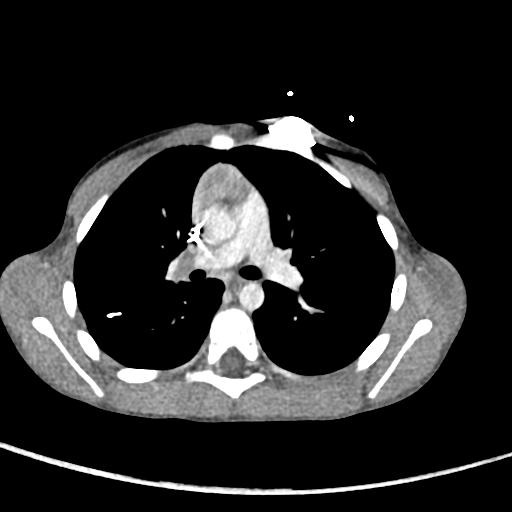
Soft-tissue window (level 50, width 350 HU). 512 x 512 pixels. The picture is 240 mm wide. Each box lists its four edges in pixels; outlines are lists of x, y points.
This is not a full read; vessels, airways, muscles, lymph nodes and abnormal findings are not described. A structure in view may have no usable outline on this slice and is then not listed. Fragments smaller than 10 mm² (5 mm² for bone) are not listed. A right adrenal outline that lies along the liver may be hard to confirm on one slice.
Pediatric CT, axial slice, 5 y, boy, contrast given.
Anatomy:
| Organ or tissue | Where |
|---|---|
| Spinal canal | outline (230, 348) (235, 348) (238, 350) (245, 360) (247, 368) (245, 374) (242, 377) (225, 376) (222, 375) (220, 372) (220, 359) (222, 355) |
| Right lung | outline (183, 146) (201, 146) (218, 152) (250, 146) (253, 149) (253, 174) (250, 178) (235, 163) (218, 159) (197, 177) (189, 203) (185, 245) (167, 263) (163, 280) (175, 286) (217, 280) (223, 285) (219, 303) (201, 342) (187, 360) (170, 367) (133, 367) (111, 355) (94, 338) (78, 302) (74, 276) (76, 257) (100, 213) (122, 185) (150, 159) with a hole (162, 204) (168, 213) (168, 226) (159, 213) with a hole (113, 309) (122, 314) (107, 318) (104, 314) with a hole (173, 313) (186, 317) (171, 327) (169, 322) |
| Left lung | outline (243, 146) (288, 152) (319, 167) (369, 209) (389, 248) (393, 275) (383, 320) (363, 349) (336, 369) (300, 373) (284, 367) (266, 352) (256, 332) (254, 313) (266, 301) (264, 285) (267, 282) (286, 288) (299, 308) (310, 316) (325, 314) (326, 310) (311, 305) (302, 294) (306, 278) (297, 263) (300, 258) (294, 249) (296, 226) (282, 199) (276, 176) (272, 177) (273, 184) (285, 222) (289, 224) (288, 244) (285, 246) (276, 239) (274, 216) (266, 197) (238, 165) (238, 150) |
| Thymus | outline (218, 163) (233, 166) (248, 182) (249, 186) (247, 192) (238, 199) (215, 198) (206, 201) (201, 207) (199, 207) (198, 189) (200, 181) (205, 172) |
| Esophagus | left=229, top=277, right=244, bottom=291 |
| Bones | outline (36, 317) (44, 317) (51, 324) (55, 334) (66, 351) (101, 390) (101, 396) (99, 396) (77, 372) (53, 340) (38, 331) (33, 326) (32, 321); left=62, top=281, right=76, bottom=316; outline (103, 196) (107, 197) (103, 205) (86, 233) (78, 241) (76, 239) (76, 236) (81, 221) (90, 209); left=77, top=330, right=98, bottom=359; outline (127, 368) (154, 370) (156, 374) (149, 381) (136, 383) (127, 382) (118, 377) (118, 372); outline (206, 370) (210, 370) (215, 375) (220, 377) (233, 379) (243, 379) (255, 373) (261, 374) (264, 376) (264, 378) (261, 381) (243, 390) (236, 398) (234, 398) (206, 381) (191, 380) (187, 377) (188, 374) (193, 374) (196, 372) (202, 372); outline (232, 308) (241, 310) (248, 317) (253, 330) (255, 344) (257, 346) (257, 355) (254, 360) (249, 360) (235, 345) (231, 345) (215, 362) (209, 363) (208, 354) (211, 343) (210, 331) (212, 323) (220, 312); left=211, top=135, right=233, bottom=148; outline (320, 163) (329, 166) (346, 177) (349, 181) (349, 186) (346, 186) (341, 183); outline (382, 334) (389, 335) (388, 342) (383, 351) (366, 368) (358, 369) (358, 362) (363, 352) (378, 336); outline (421, 319) (428, 319) (431, 322) (432, 326) (429, 331) (414, 340) (412, 344) (404, 352) (393, 371) (380, 387) (377, 393) (373, 397) (370, 397) (370, 392) (391, 365) (408, 339) (414, 326); left=378, top=216, right=397, bottom=248; left=391, top=274, right=406, bottom=310 |
| Skin surface | outline (279, 117) (299, 118) (325, 135) (368, 155) (383, 173) (414, 236) (449, 262) (461, 278) (466, 297) (463, 321) (433, 375) (403, 399) (350, 417) (328, 421) (227, 423) (131, 419) (67, 397) (38, 377) (1, 329) (1, 267) (40, 248) (54, 237) (69, 198) (83, 175) (118, 147) (155, 132) (194, 123) (260, 123) |